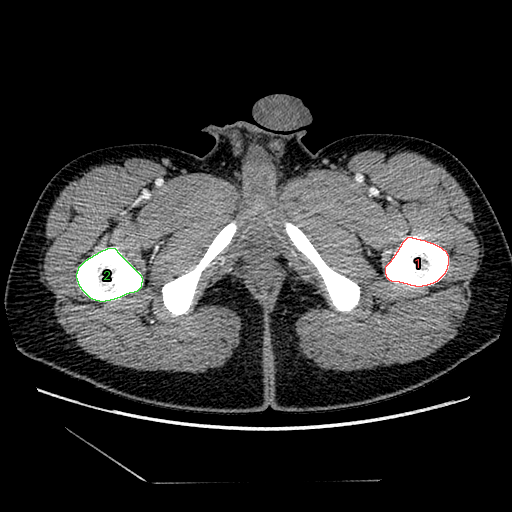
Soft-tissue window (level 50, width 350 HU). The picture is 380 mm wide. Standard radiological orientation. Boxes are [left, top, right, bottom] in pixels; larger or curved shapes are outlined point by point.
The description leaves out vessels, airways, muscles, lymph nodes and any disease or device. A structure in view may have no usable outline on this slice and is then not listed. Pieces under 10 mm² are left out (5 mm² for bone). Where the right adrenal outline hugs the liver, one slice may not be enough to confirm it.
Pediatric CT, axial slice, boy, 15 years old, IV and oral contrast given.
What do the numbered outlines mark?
1: left proximal femur
2: right proximal femur
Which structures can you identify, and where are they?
[{"structure": "right proximal femur", "location": ["outline 107,248 115,248 141,275 142,282 141,287 137,291 114,299 99,301 90,298 81,289 76,273 78,267 85,260"]},
{"structure": "left proximal femur", "location": ["[385, 237, 448, 286]"]},
{"structure": "other bones", "location": ["outline 229,224 234,225 235,231 228,244 202,270 189,307 184,313 175,314 171,312 164,304 162,294 163,287 169,282 193,270 202,259 216,236", "outline 288,224 297,227 301,231 328,267 358,286 359,298 357,303 351,309 341,311 333,304 318,269 291,240 286,230 286,226"]},
{"structure": "skin surface", "location": ["outline 275,94 292,96 305,105 310,119 304,140 313,150 349,136 395,134 431,142 452,154 468,170 510,244 510,293 493,343 418,389 378,403 324,413 264,411 251,415 210,415 172,411 102,391 26,356 14,338 4,291 26,224 53,176 74,159 112,146 157,144 190,154 203,154 212,145 213,128 247,119 260,99"]}]